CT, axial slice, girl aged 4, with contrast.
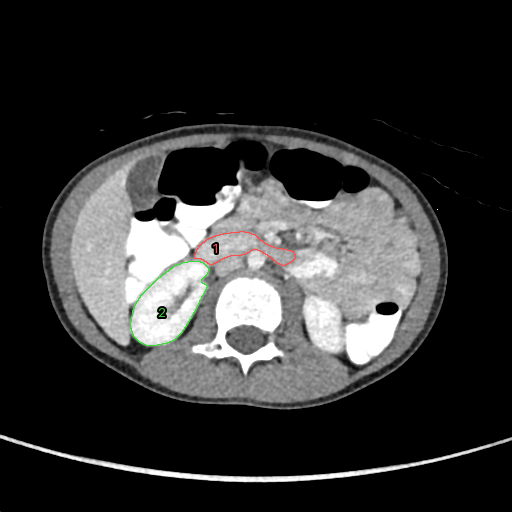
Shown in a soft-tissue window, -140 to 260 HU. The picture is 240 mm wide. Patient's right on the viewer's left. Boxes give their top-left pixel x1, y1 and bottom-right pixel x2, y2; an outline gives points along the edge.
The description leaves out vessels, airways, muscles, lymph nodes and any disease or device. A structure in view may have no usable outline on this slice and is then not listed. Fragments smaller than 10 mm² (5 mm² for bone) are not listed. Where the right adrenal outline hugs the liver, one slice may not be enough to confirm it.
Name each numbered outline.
1: duodenum
2: right kidney
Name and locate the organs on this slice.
The spinal canal is at outline [240, 328, 257, 330, 262, 337, 261, 345, 256, 349, 250, 351, 236, 347, 231, 341, 231, 336]. Liver at outline [130, 162, 123, 178, 123, 189, 130, 206, 122, 250, 123, 294, 128, 324, 128, 341, 123, 345, 102, 329, 86, 307, 74, 279, 71, 241, 78, 216, 90, 196]; 15.6 cm². Gallbladder at outline [150, 155, 159, 155, 162, 158, 152, 189, 153, 201, 147, 207, 136, 208, 131, 203, 125, 190, 126, 175, 137, 160]; 3.1 cm². The duodenum is at outline [239, 231, 255, 234, 271, 246, 291, 250, 294, 252, 295, 258, 291, 262, 281, 265, 256, 249, 245, 254, 225, 257, 213, 264, 209, 264, 200, 258, 194, 258, 196, 249, 206, 239, 223, 233]; 4.3 cm². The small intestine is at outline [267, 179, 272, 180, 286, 198, 315, 212, 327, 210, 343, 196, 360, 195, 373, 187, 385, 191, 393, 200, 394, 214, 408, 219, 416, 237, 419, 270, 416, 288, 407, 307, 393, 298, 376, 299, 364, 318, 348, 319, 332, 299, 305, 293, 284, 269, 295, 261, 297, 251, 309, 246, 339, 258, 348, 249, 340, 235, 322, 225, 260, 233, 248, 229, 211, 233, 216, 224, 238, 209, 247, 189]; 30.5 cm². Large intestine at outline [241, 139, 259, 140, 275, 148, 306, 146, 347, 164, 360, 166, 370, 175, 369, 187, 359, 193, 343, 194, 326, 208, 316, 210, 292, 200, 271, 177, 266, 177, 244, 188, 230, 214, 214, 222, 205, 237, 185, 257, 162, 271, 129, 302, 125, 292, 128, 227, 135, 210, 146, 210, 156, 201, 156, 183, 166, 155, 187, 145, 218, 145]; outline [381, 300, 393, 300, 396, 302, 401, 307, 401, 317, 389, 344, 369, 362, 361, 365, 356, 364, 346, 352, 345, 325, 349, 322, 364, 322, 370, 315, 372, 305]; 40.8 cm². The right kidney is at outline [187, 261, 203, 262, 209, 269, 201, 280, 207, 287, 191, 318, 172, 341, 157, 345, 139, 342, 130, 328, 136, 301, 158, 277, 174, 265]; 9.6 cm². Left kidney at outline [311, 296, 324, 298, 333, 302, 337, 306, 342, 326, 342, 344, 339, 351, 332, 352, 320, 349, 312, 341, 304, 315, 304, 301]; 3.8 cm². The bones are at outline [239, 277, 257, 278, 272, 286, 279, 296, 281, 310, 281, 319, 272, 331, 242, 323, 225, 332, 227, 344, 243, 355, 251, 354, 270, 342, 282, 353, 267, 360, 253, 361, 245, 372, 240, 361, 234, 356, 208, 357, 192, 350, 194, 346, 209, 344, 215, 339, 218, 332, 216, 321, 218, 299, 224, 287]. The skin surface is at outline [213, 122, 284, 125, 332, 136, 398, 168, 424, 194, 445, 239, 445, 292, 428, 334, 411, 356, 392, 372, 343, 398, 304, 409, 193, 403, 161, 395, 121, 375, 85, 351, 64, 328, 50, 299, 42, 262, 46, 219, 61, 190, 87, 164, 116, 147, 169, 128].